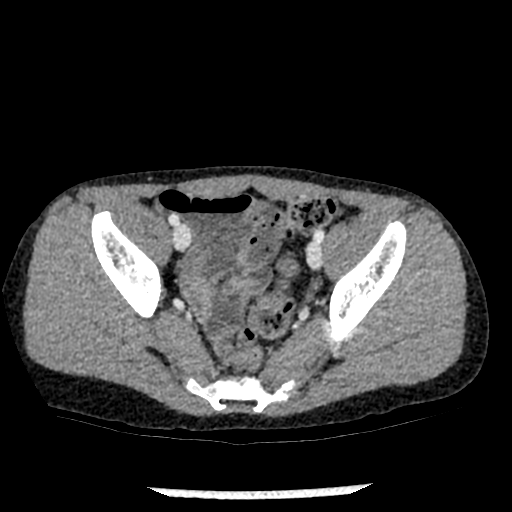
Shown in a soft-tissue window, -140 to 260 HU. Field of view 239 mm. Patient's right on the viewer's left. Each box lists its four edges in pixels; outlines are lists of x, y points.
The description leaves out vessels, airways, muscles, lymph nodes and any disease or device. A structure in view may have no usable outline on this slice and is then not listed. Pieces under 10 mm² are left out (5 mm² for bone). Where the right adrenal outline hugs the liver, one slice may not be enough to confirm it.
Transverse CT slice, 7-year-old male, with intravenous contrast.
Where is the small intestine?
Outline (169, 188) (200, 197) (248, 194) (268, 202) (285, 217) (284, 238) (271, 261) (266, 285) (251, 298) (240, 323) (218, 330) (210, 340) (178, 285) (177, 268) (192, 242) (192, 234) (177, 214) (158, 206) (159, 193); 25.4 cm².
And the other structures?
Large intestine: outline (285, 253) (292, 253) (300, 265) (300, 271) (292, 287) (296, 308) (290, 328) (285, 334) (275, 339) (265, 339) (259, 334) (252, 345) (228, 366) (226, 365) (214, 351) (215, 336) (231, 326) (242, 327) (246, 324) (250, 306) (272, 288) (276, 263); left=286, top=196, right=337, bottom=238; 12.1 cm²
Rectum: left=232, top=346, right=262, bottom=374; 1.4 cm²
Bones: outline (102, 211) (110, 213) (114, 225) (155, 264) (158, 270) (160, 295) (149, 317) (140, 315) (127, 302) (97, 258) (91, 236) (91, 223) (93, 217); outline (190, 378) (202, 388) (212, 385) (220, 380) (231, 380) (238, 382) (241, 385) (243, 383) (241, 381) (242, 379) (253, 378) (257, 380) (260, 387) (270, 395) (273, 395) (286, 382) (292, 380) (294, 384) (286, 392) (288, 396) (285, 400) (270, 402) (260, 412) (254, 411) (253, 409) (258, 403) (256, 399) (220, 398) (218, 401) (219, 403) (225, 405) (225, 407) (221, 410) (216, 410) (205, 398) (191, 392) (186, 387); outline (395, 221) (400, 222) (405, 228) (406, 239) (401, 264) (394, 278) (365, 315) (343, 336) (336, 337) (329, 316) (330, 299) (335, 285) (369, 253) (388, 224)
Skin surface: outline (230, 165) (295, 167) (381, 182) (413, 192) (435, 206) (463, 240) (485, 292) (489, 317) (488, 345) (474, 378) (459, 391) (436, 401) (348, 423) (285, 431) (143, 429) (65, 411) (49, 402) (24, 362) (1, 300) (1, 280) (33, 220) (59, 194) (94, 178) (139, 171)